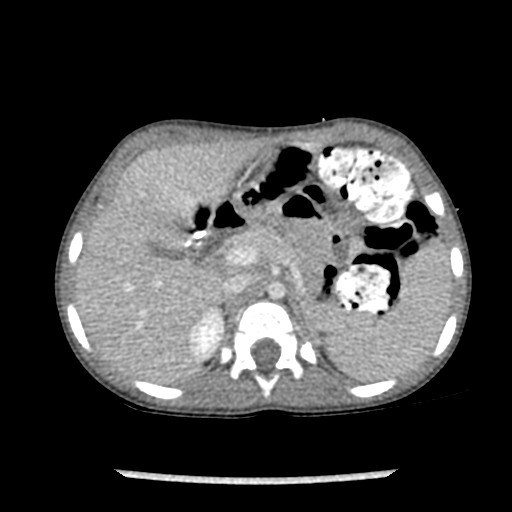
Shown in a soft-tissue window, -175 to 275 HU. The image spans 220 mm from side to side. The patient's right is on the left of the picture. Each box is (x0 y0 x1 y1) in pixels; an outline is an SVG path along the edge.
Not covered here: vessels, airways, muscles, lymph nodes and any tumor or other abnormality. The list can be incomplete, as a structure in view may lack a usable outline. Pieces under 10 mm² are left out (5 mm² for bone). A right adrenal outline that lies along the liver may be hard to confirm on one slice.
Transverse CT slice, male under 2 years old, IV contrast given.
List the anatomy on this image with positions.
The spinal canal is at outline M260 339H272L280 347L281 350L276 361L267 367L258 364L252 355V346L257 340Z. The liver is at outline M261 138H272L273 141L237 168L224 196L198 199L194 203L189 223L176 229L180 247H167L155 241L149 245L153 258L175 263L190 262L227 285L224 303L206 305L187 331L189 353L192 361L200 367L199 371L162 382L143 381L117 372L98 355L84 331L77 308L76 281L88 234L98 216L113 202L125 169L138 155L149 150Z. The gallbladder is at (150 244 185 261). Spleen: outline M434 239L441 240L448 251L450 297L445 322L432 349L417 366L392 379L368 382L350 377L334 362L326 339L339 332L377 326L388 320L402 303L405 268Z. Stomach at outline M285 140L309 142L317 151L315 164L302 184L269 207L249 215L232 197V193L238 187L258 177L270 164L278 151L279 144Z. Pancreas at outline M254 230H261L282 241L293 252L294 258L288 263L278 264L268 258L258 246L251 245L241 247H229L225 244L231 236L244 234Z; outline M307 300L314 301L337 310L367 315L372 319L373 323L362 327L347 328L335 331H325L318 329L314 327L308 319L306 308Z. The duodenum is at outline M228 197L231 198L238 209L246 215L250 224L246 230L233 233L223 239L221 253L228 269V276L222 278L196 264L192 260V257L211 243L212 237L210 227L214 210L220 202Z. The small intestine is at outline M310 181L328 189L363 218L357 235L332 233L330 236L337 270L331 285L330 303L310 296L293 248L277 235L251 224L254 216L272 208Z; outline M416 197L422 199L438 219L441 227L440 238L435 237L426 243L424 242L416 234L413 223L405 217L404 208L406 204Z. The large intestine is at outline M202 201L214 202V206L208 225L210 241L201 249L196 251H190L185 247L183 243L184 241L179 233V229L187 228L191 224L194 208L198 202Z; outline M271 146H274L276 150L265 167L250 180L232 187V184L237 173L254 157Z; outline M336 143H356L383 150L408 169L417 188V194L403 207V217L411 223L421 246L401 271L399 305L379 323L367 312L340 309L334 303L333 288L339 265L332 238L335 235L359 236L366 220L315 179L321 150Z. The right kidney is at outline M210 306H218L221 309L224 324L223 338L219 348L209 359L201 363H197L194 360L190 349L189 333L192 327L202 317L203 311Z. Skeleton: (67 305 89 349); (69 232 82 262); (135 381 181 399); (221 347 231 362); outline M259 302L274 303L282 307L287 314L292 325V330L288 333L295 337L297 343L294 357L302 369L299 377H295L293 371L288 367L281 369L276 367L281 354V346L271 337H262L251 345L250 355L255 368H244L236 378L232 377L231 371L236 360L234 339L239 331L240 320L249 306Z; (256 375 277 395); (300 342 315 363); (350 379 394 397); (425 192 443 215); (434 316 456 355); (450 247 463 276). Outer skin contour at outline M344 117L376 121L406 136L441 181L459 218L469 253L470 300L459 340L440 370L413 393L383 407L324 416L267 414L205 418L163 415L133 405L99 383L79 361L64 333L56 304L55 267L67 222L82 193L115 146L134 130L168 119L292 126Z.